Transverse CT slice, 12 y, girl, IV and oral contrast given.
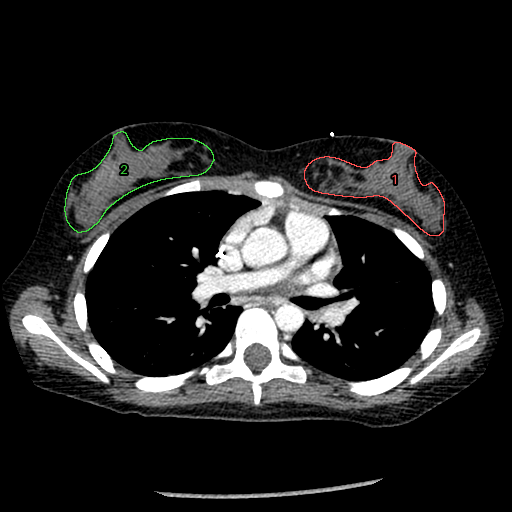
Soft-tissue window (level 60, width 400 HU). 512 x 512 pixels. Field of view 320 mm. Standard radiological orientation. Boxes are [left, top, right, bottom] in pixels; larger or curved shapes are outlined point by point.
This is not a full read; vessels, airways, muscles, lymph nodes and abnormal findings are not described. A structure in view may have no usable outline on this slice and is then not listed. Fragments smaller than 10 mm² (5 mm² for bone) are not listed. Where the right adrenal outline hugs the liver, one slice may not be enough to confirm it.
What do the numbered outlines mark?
1: left breast
2: right breast
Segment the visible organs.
The spinal canal is at [243, 342, 272, 372]. The right lung is at outline 188,192 223,192 256,202 254,207 233,220 219,239 217,251 204,265 200,249 192,245 189,250 200,267 193,276 195,284 189,293 197,312 193,321 197,330 195,338 198,341 206,332 206,326 212,324 206,313 209,315 214,308 224,310 234,306 239,308 239,312 230,337 215,354 207,355 202,351 184,368 169,365 163,372 146,375 122,364 97,339 88,317 86,286 111,236 127,220 153,202 with a hole 159,315 175,315 177,319 166,325 153,319; [210, 294, 228, 305]. Left lung at outline 331,216 352,216 390,232 429,275 433,309 425,333 400,364 376,377 355,378 345,372 319,367 299,354 292,344 298,331 307,323 314,332 321,334 324,342 332,338 342,348 340,333 346,319 362,302 354,292 359,285 340,287 335,283 344,262 329,221 with a hole 380,327 385,329 376,337 372,332. Esophagus: [248, 299, 269, 307]. The right breast is at outline 120,131 125,132 139,150 156,140 191,138 206,145 214,160 201,174 161,179 129,192 112,204 91,228 77,232 67,222 64,211 70,181 75,175 94,168 108,151 113,135. Left breast at outline 394,142 415,150 414,165 420,182 423,185 432,182 443,198 443,231 439,235 424,232 382,196 353,197 321,193 306,184 304,170 316,158 335,157 366,167 376,160 387,159. Bones: outline 27,315 36,315 40,317 67,347 82,359 95,366 105,376 107,381 103,381 74,360 51,338 43,334 34,334 28,331 22,322 23,318; [73, 293, 86, 330]; outline 105,234 108,235 107,241 92,266 87,271 85,271 84,264 88,252 94,243; outline 93,343 101,347 109,356 114,372 112,373 106,371 94,359 89,349 89,345; outline 188,372 192,373 185,378 180,385 170,390 160,392 144,391 136,385 136,383 139,380 145,377 167,377 185,374; [167, 180, 199, 194]; outline 254,307 263,309 273,320 277,332 280,361 286,366 300,366 306,375 305,381 302,383 282,377 261,382 259,384 261,395 258,403 254,401 252,381 235,376 219,383 209,384 206,381 206,374 201,373 204,368 210,370 214,366 223,366 233,360 236,353 236,327 239,318 243,312 with a hole 254,342 266,346 271,353 270,363 258,376 251,373 243,360 244,350; [219, 344, 231, 356]; [255, 182, 283, 198]; [282, 344, 295, 358]; [330, 208, 340, 214]; outline 401,368 409,368 410,371 399,383 381,393 374,395 362,395 351,390 352,384 354,383 374,380; outline 395,229 401,230 411,236 420,246 423,252 423,257 419,257 411,251 397,236 394,230; outline 475,328 479,330 479,335 471,346 467,349 457,351 450,355 423,377 413,383 411,382 412,378 436,360 456,339 466,332; [421, 329, 441, 358]; [432, 280, 446, 313]. Skin surface: outline 156,121 207,126 265,149 325,136 361,135 394,140 419,153 447,180 465,206 501,303 499,332 479,376 413,421 393,427 369,427 329,419 249,422 150,417 113,411 38,385 31,377 14,339 1,296 1,285 28,249 48,199 71,163 99,139 118,128.